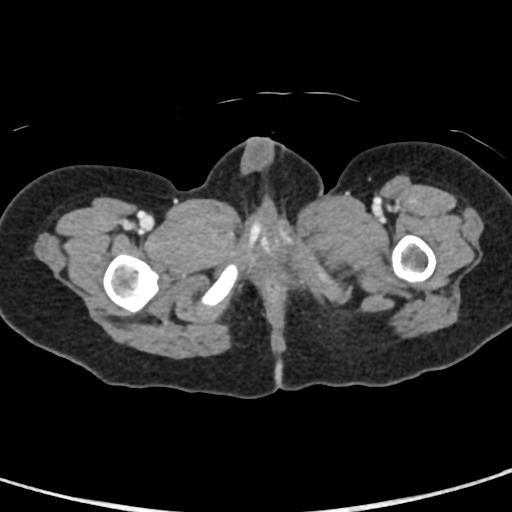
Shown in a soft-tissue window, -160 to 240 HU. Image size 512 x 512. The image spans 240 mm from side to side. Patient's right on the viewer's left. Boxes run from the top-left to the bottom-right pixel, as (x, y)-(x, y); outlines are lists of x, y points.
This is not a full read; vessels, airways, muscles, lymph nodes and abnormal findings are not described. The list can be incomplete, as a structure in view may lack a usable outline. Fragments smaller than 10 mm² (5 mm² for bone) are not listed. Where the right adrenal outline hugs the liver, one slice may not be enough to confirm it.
Axial CT, 2 y, boy, with contrast.
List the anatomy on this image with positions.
[{"structure": "right proximal femur", "location": ["(103, 254)-(159, 312)"]},
{"structure": "gonad (testis)", "location": ["(241, 137)-(273, 174)"]},
{"structure": "left proximal femur", "location": ["(392, 234)-(435, 282)"]},
{"structure": "other bones", "location": ["outline (229, 266) (233, 266) (236, 269) (236, 275) (228, 292) (218, 302) (214, 304) (208, 304) (204, 302) (203, 298) (206, 293)"]},
{"structure": "skin surface", "location": ["outline (251, 135) (274, 139) (302, 156) (318, 171) (327, 190) (336, 184) (348, 163) (359, 154) (392, 142) (433, 142) (458, 150) (476, 162) (510, 188) (510, 331) (498, 335) (448, 367) (399, 383) (379, 387) (319, 385) (244, 398) (158, 386) (114, 385) (31, 343) (1, 323) (1, 207) (27, 184) (58, 168) (103, 164) (145, 170) (186, 191) (201, 185) (214, 166)"]}]